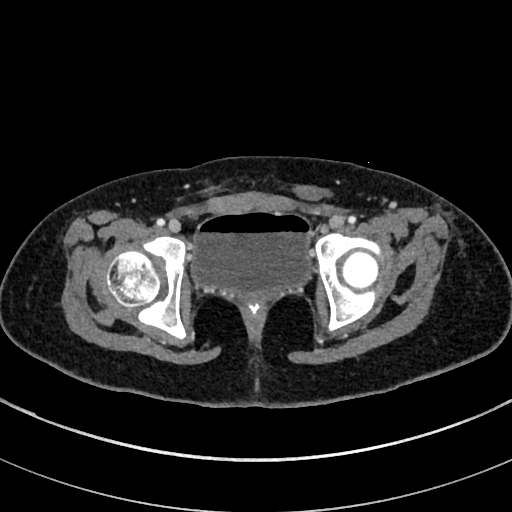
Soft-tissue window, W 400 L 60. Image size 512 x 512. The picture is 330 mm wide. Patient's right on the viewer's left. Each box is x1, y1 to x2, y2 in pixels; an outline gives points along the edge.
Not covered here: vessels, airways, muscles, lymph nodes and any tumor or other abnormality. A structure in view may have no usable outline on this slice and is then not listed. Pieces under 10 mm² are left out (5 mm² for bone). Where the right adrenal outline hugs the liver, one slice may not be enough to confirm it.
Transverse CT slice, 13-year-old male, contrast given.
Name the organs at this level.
Urinary bladder, rectum, gonad (testis), right femoral head and left femoral head.
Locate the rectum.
Outline [250, 297, 260, 298, 265, 302, 261, 316, 255, 322, 250, 320, 243, 307, 243, 302].
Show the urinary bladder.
Outline [255, 210, 298, 214, 308, 220, 308, 253, 312, 265, 307, 281, 260, 294, 242, 294, 197, 285, 190, 274, 193, 236, 197, 227, 212, 216].
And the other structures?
- Gonad (testis): outline [295, 186, 318, 187, 323, 191, 323, 194, 321, 198, 317, 200, 304, 199, 294, 192, 293, 187]
- Right femoral head: outline [125, 252, 136, 252, 143, 255, 149, 260, 155, 271, 158, 279, 158, 290, 155, 296, 146, 303, 125, 305, 115, 298, 108, 287, 107, 274, 109, 266, 115, 257]
- Left femoral head: outline [360, 252, 371, 256, 375, 260, 377, 265, 377, 276, 374, 281, 370, 284, 362, 287, 357, 287, 350, 284, 346, 280, 343, 269, 347, 259, 351, 255]
- Other bones: outline [164, 236, 181, 241, 185, 247, 182, 263, 183, 272, 179, 288, 179, 317, 185, 333, 181, 338, 163, 329, 144, 323, 139, 319, 141, 311, 156, 302, 163, 301, 168, 294, 165, 260, 144, 247, 147, 243]; outline [329, 234, 362, 238, 373, 242, 379, 250, 374, 252, 367, 248, 351, 248, 335, 261, 335, 274, 338, 282, 356, 294, 371, 292, 373, 294, 373, 303, 360, 317, 334, 329, 329, 326, 330, 303, 320, 274, 320, 265, 316, 253, 317, 242]
- Outer skin contour: outline [233, 156, 302, 156, 337, 160, 406, 178, 438, 194, 464, 212, 510, 266, 510, 333, 491, 352, 467, 365, 393, 391, 328, 405, 273, 409, 200, 407, 107, 391, 69, 377, 33, 358, 1, 332, 1, 274, 27, 236, 52, 211, 76, 196, 118, 178, 152, 170, 185, 168]